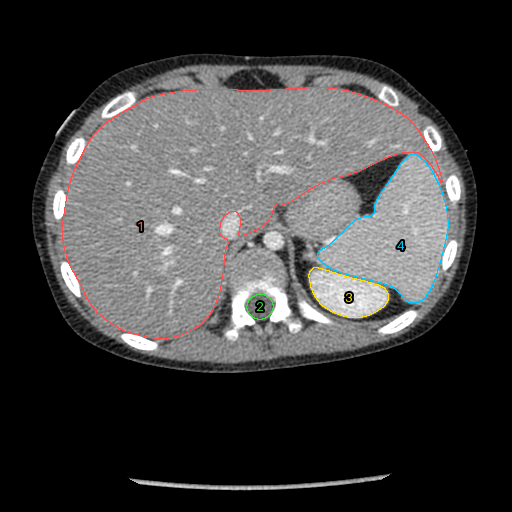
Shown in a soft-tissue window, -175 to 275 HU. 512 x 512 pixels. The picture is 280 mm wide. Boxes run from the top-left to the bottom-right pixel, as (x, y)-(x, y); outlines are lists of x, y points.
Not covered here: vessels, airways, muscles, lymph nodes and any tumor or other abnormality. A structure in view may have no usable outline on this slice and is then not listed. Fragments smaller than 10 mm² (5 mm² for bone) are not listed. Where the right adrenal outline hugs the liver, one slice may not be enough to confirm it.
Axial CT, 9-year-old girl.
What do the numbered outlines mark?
1: liver
2: spinal canal
3: left kidney
4: spleen
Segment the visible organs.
[{"structure": "spinal canal", "location": ["(246, 294)-(273, 319)"]},
{"structure": "liver", "location": ["outline (306, 87) (348, 90) (402, 113) (415, 125) (431, 149) (442, 181) (419, 153) (402, 152) (359, 171) (320, 183) (287, 203) (278, 203) (267, 222) (247, 234) (238, 234) (240, 218) (235, 211) (230, 211) (221, 220) (219, 228) (220, 234) (228, 241) (219, 295) (208, 317) (181, 335) (154, 338) (130, 333) (97, 313) (68, 263) (62, 240) (68, 185) (92, 135) (114, 116) (159, 94) (196, 89)"]},
{"structure": "spleen", "location": ["outline (410, 154) (418, 155) (432, 170) (445, 201) (448, 219) (435, 279) (426, 296) (418, 302) (406, 301) (389, 285) (331, 269) (317, 257) (319, 250) (355, 219) (374, 212) (379, 194)"]},
{"structure": "stomach", "location": ["outline (336, 179) (350, 183) (358, 192) (361, 204) (355, 217) (333, 234) (320, 240) (309, 240) (296, 235) (286, 221) (288, 207) (309, 191)"]},
{"structure": "left adrenal gland", "location": ["(303, 242)-(320, 264)"]},
{"structure": "left kidney", "location": ["outline (313, 267) (378, 284) (387, 291) (388, 300) (377, 311) (362, 317) (347, 317) (334, 313) (322, 306) (312, 292) (308, 274)"]},
{"structure": "bones", "location": ["(53, 190)-(65, 218)", "outline (63, 262) (66, 262) (68, 264) (78, 283) (80, 292) (78, 296) (66, 285) (61, 274) (61, 265)", "(66, 138)-(84, 163)", "outline (129, 92) (133, 95) (134, 101) (128, 107) (110, 117) (102, 116) (104, 108) (110, 102) (119, 96) (122, 96)", "outline (126, 333) (137, 335) (155, 342) (156, 347) (151, 350) (136, 348) (127, 343) (121, 337) (123, 334)", "outline (267, 277) (272, 277) (277, 281) (280, 291) (285, 294) (290, 313) (285, 318) (285, 321) (282, 319) (275, 322) (270, 320) (270, 316) (275, 307) (275, 299) (272, 295) (268, 295) (260, 288) (255, 287) (249, 293) (244, 302) (244, 308) (253, 319) (254, 323) (251, 325) (245, 324) (238, 328) (236, 331) (237, 336) (234, 339) (229, 338) (226, 333) (232, 330) (235, 326) (232, 319) (233, 298) (241, 289) (245, 289) (248, 283) (258, 283)", "(289, 323)-(300, 331)", "(300, 302)-(329, 323)", "(379, 86)-(397, 105)", "outline (411, 310) (414, 311) (416, 315) (413, 320) (405, 327) (392, 333) (382, 333) (379, 331) (381, 328) (396, 318)", "(423, 126)-(441, 151)", "(442, 240)-(457, 269)", "(445, 175)-(460, 201)"]},
{"structure": "skin surface", "location": ["outline (196, 53) (339, 55) (372, 60) (402, 76) (444, 116) (469, 159) (475, 181) (477, 211) (473, 245) (463, 283) (452, 306) (435, 325) (406, 343) (366, 355) (237, 373) (185, 371) (135, 362) (91, 344) (71, 328) (48, 286) (32, 226) (34, 188) (50, 145) (70, 113) (109, 77) (138, 64)"]}]